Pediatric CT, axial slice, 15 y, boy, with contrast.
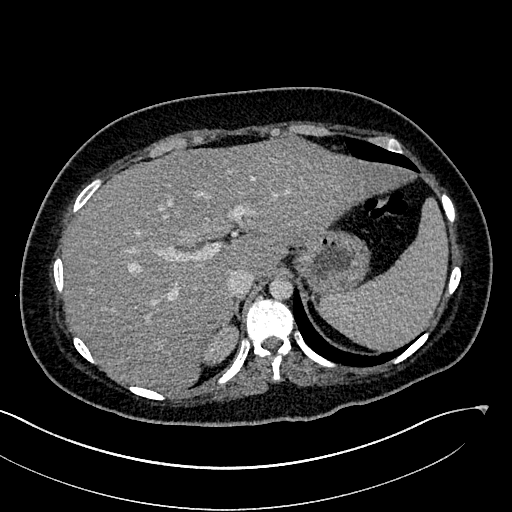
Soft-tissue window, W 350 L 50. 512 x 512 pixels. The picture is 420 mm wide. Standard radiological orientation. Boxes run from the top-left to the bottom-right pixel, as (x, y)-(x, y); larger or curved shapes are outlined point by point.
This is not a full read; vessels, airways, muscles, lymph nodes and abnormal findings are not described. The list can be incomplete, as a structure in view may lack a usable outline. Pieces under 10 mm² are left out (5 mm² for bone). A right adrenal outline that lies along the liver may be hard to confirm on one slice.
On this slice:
| Label | Position |
|---|---|
| Spinal canal | outline (272, 336) (281, 339) (282, 343) (277, 349) (270, 351) (264, 348) (262, 346) (262, 343) (265, 339) |
| Left lung | outline (296, 295) (299, 298) (309, 323) (330, 346) (336, 348) (340, 352) (346, 352) (357, 356) (366, 356) (368, 358) (377, 358) (383, 354) (391, 354) (394, 352) (395, 355) (386, 361) (376, 363) (374, 365) (349, 365) (341, 361) (333, 361) (317, 353) (306, 342) (296, 322) (296, 318) (294, 316) (294, 299); outline (350, 138) (354, 140) (360, 140) (362, 142) (367, 142) (374, 146) (378, 146) (388, 152) (400, 154) (404, 156) (414, 167) (410, 168) (402, 165) (397, 165) (395, 163) (388, 163) (386, 161) (373, 161) (371, 159) (363, 159) (361, 157) (357, 157) (352, 154) (352, 152) (346, 144) (346, 141) |
| Liver | outline (283, 136) (298, 136) (346, 156) (400, 166) (417, 176) (358, 201) (309, 243) (289, 247) (274, 272) (264, 280) (258, 280) (246, 265) (233, 267) (225, 279) (225, 288) (232, 301) (230, 311) (206, 338) (200, 356) (201, 371) (189, 386) (174, 392) (161, 392) (127, 385) (109, 375) (72, 329) (64, 302) (64, 248) (70, 224) (77, 213) (112, 176) (136, 164) (180, 150) (237, 146) |
| Spleen | outline (430, 196) (440, 210) (448, 250) (447, 272) (437, 306) (422, 331) (398, 347) (385, 351) (362, 345) (321, 316) (318, 300) (322, 296) (357, 288) (385, 273) (417, 237) (422, 206) |
| Stomach | outline (327, 230) (345, 231) (358, 237) (368, 248) (370, 261) (364, 278) (356, 286) (347, 290) (317, 294) (310, 289) (306, 279) (296, 269) (293, 258) |
| Large intestine | outline (396, 188) (401, 188) (403, 190) (409, 204) (408, 211) (400, 216) (384, 217) (371, 222) (368, 219) (368, 215) (363, 208) (362, 203) (368, 198) (374, 196) (383, 196) |
| Right adrenal gland | outline (238, 299) (238, 310) (241, 319) (240, 320) (234, 314) (229, 322) (222, 325) (230, 315) (234, 301) |
| Right kidney | outline (229, 324) (233, 324) (238, 331) (238, 338) (234, 348) (229, 355) (221, 362) (217, 364) (205, 363) (202, 360) (202, 356) (206, 341) (218, 329) |
| Skeleton | outline (57, 260) (61, 262) (63, 275) (63, 284) (60, 289) (56, 285) (56, 281) (54, 278) (54, 264); outline (93, 182) (96, 182) (97, 186) (87, 200) (80, 207) (75, 209) (74, 205) (77, 198) (81, 192); outline (76, 338) (78, 338) (88, 350) (91, 356) (91, 361) (84, 357) (77, 350) (74, 344) (74, 340); outline (132, 387) (139, 387) (151, 390) (160, 395) (161, 398) (153, 399) (138, 395) (131, 390); outline (244, 342) (247, 342) (249, 345) (247, 348) (246, 356) (239, 370) (226, 381) (220, 381) (222, 376) (232, 366) (237, 358) (242, 344); outline (263, 300) (282, 304) (291, 315) (291, 328) (286, 336) (290, 347) (286, 353) (279, 352) (279, 349) (283, 344) (283, 340) (276, 335) (269, 335) (260, 342) (260, 345) (268, 352) (267, 355) (260, 355) (254, 351) (254, 341) (248, 332) (248, 312) (254, 305); outline (278, 356) (281, 357) (279, 363) (279, 375) (277, 378) (275, 378) (272, 363) (274, 359); outline (296, 333) (300, 335) (303, 342) (308, 348) (326, 360) (330, 365) (323, 365) (309, 357) (296, 340); outline (425, 334) (427, 336) (426, 339) (416, 350) (404, 359) (397, 361) (397, 359) (412, 344); outline (444, 196) (449, 199) (453, 207) (452, 219) (448, 217) (444, 209) (442, 203) (442, 197); outline (455, 268) (459, 270) (459, 281) (455, 288) (452, 291) (450, 291) (450, 277) (452, 271) |
| Outer skin contour | outline (287, 86) (345, 90) (393, 108) (437, 144) (469, 185) (483, 213) (493, 256) (487, 307) (479, 330) (465, 354) (446, 369) (380, 399) (344, 407) (307, 421) (277, 420) (258, 425) (205, 427) (147, 423) (94, 407) (56, 385) (36, 361) (24, 334) (20, 313) (20, 273) (36, 215) (64, 165) (99, 130) (142, 108) (203, 94) |